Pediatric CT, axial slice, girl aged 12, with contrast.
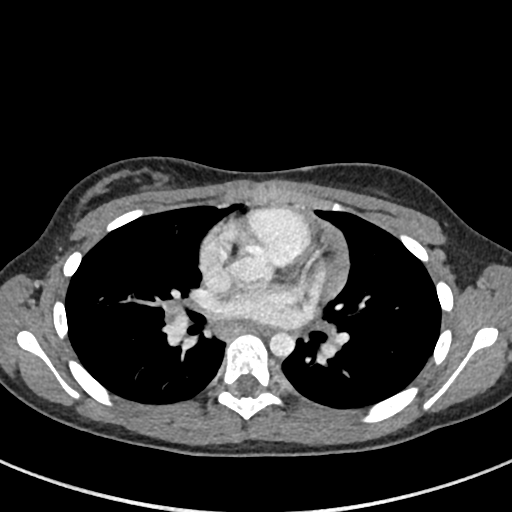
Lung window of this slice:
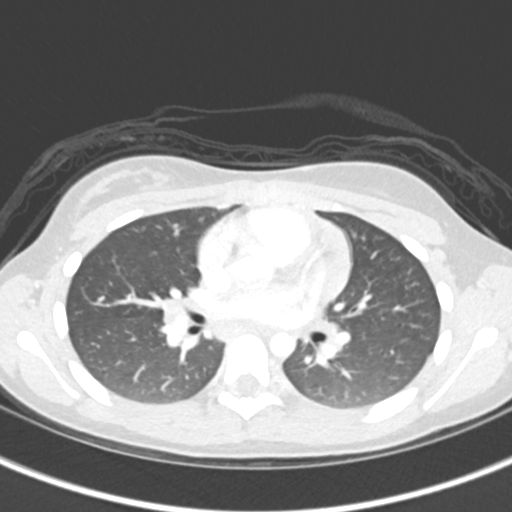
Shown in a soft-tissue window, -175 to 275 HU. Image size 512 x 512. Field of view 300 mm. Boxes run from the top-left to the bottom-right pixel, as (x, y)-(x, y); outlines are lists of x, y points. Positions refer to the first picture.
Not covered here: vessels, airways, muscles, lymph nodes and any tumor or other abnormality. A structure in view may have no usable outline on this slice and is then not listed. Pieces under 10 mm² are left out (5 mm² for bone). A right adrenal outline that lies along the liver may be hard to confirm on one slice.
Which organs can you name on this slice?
Right lung, right breast, heart, vertebral canal, esophagus, left lung, thymus and left breast.
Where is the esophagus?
At (235, 322)-(274, 339); area 1.6 cm².
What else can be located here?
Right lung: outline (197, 206) (232, 210) (217, 221) (199, 243) (197, 267) (201, 278) (198, 285) (185, 296) (172, 288) (169, 298) (157, 297) (150, 304) (163, 310) (161, 330) (167, 343) (173, 348) (180, 348) (183, 355) (199, 338) (198, 334) (188, 332) (193, 324) (189, 313) (200, 314) (205, 320) (200, 332) (202, 335) (225, 345) (221, 363) (210, 381) (187, 399) (170, 403) (128, 399) (98, 381) (82, 364) (72, 346) (66, 316) (70, 281) (84, 256) (113, 230) (143, 216); area 73.0 cm²
Right breast: outline (139, 165) (155, 166) (176, 173) (179, 177) (180, 186) (174, 189) (140, 192) (111, 199) (97, 205) (78, 219) (73, 218) (72, 208) (76, 199) (91, 184) (116, 170); area 9.3 cm²
Heart: outline (270, 205) (292, 206) (305, 211) (329, 254) (331, 271) (321, 309) (298, 331) (258, 320) (217, 316) (208, 311) (200, 300) (203, 279) (200, 248) (205, 237) (232, 214); area 45.8 cm²
Vertebral canal: (233, 376)-(259, 395)
Left lung: outline (320, 211) (352, 214) (396, 238) (423, 265) (439, 302) (439, 333) (421, 369) (402, 389) (367, 405) (333, 407) (310, 399) (295, 388) (282, 369) (283, 362) (297, 342) (309, 342) (313, 332) (325, 336) (315, 349) (314, 360) (325, 367) (350, 339) (346, 331) (325, 316) (327, 306) (348, 280) (350, 249) (344, 233) (321, 217) with a hole (366, 296) (365, 306) (359, 309) (358, 303); area 59.8 cm²
Thymus: outline (312, 216) (317, 216) (337, 228) (343, 235) (347, 246) (347, 276) (342, 288) (331, 299) (327, 298) (327, 291) (333, 273) (332, 257) (328, 245) (314, 222); area 4.7 cm²
Left breast: (365, 185)-(397, 200)
Bone: outline (21, 331) (28, 331) (33, 335) (59, 376) (73, 390) (77, 392) (79, 395) (78, 397) (76, 398) (71, 396) (62, 387) (55, 374) (39, 356) (30, 351) (25, 350) (19, 345) (17, 342) (17, 335); (53, 302)-(67, 337); (63, 252)-(81, 275); outline (71, 361) (74, 361) (80, 365) (105, 390) (110, 403) (109, 405) (99, 402) (93, 398) (78, 383) (72, 374) (69, 366) (69, 363); outline (134, 210) (140, 210) (142, 213) (134, 219) (113, 229) (107, 229) (107, 226) (116, 218); outline (222, 392) (228, 392) (238, 399) (243, 397) (256, 398) (262, 393) (270, 393) (277, 397) (280, 402) (268, 404) (255, 412) (247, 419) (245, 419) (235, 410) (221, 403) (218, 400) (218, 396); (224, 335)-(269, 386); outline (410, 388) (416, 388) (417, 391) (412, 400) (402, 409) (393, 415) (379, 421) (369, 422) (364, 420) (375, 405); outline (401, 236) (407, 236) (415, 240) (426, 251) (428, 257) (427, 259) (423, 260) (410, 251) (403, 243); outline (485, 327) (492, 327) (497, 330) (498, 333) (495, 341) (489, 346) (476, 350) (470, 356) (445, 391) (429, 407) (425, 408) (424, 404) (443, 386) (465, 358) (472, 346) (475, 335) (479, 330); (434, 330)-(451, 364); (437, 282)-(453, 310)
Body surface (skin): outline (142, 156) (181, 158) (217, 168) (249, 172) (365, 162) (391, 166) (416, 177) (462, 221) (510, 249) (510, 400) (475, 417) (391, 447) (359, 453) (290, 457) (200, 457) (139, 447) (85, 433) (31, 408) (0, 384) (1, 266) (40, 236) (62, 199) (79, 181) (113, 162)